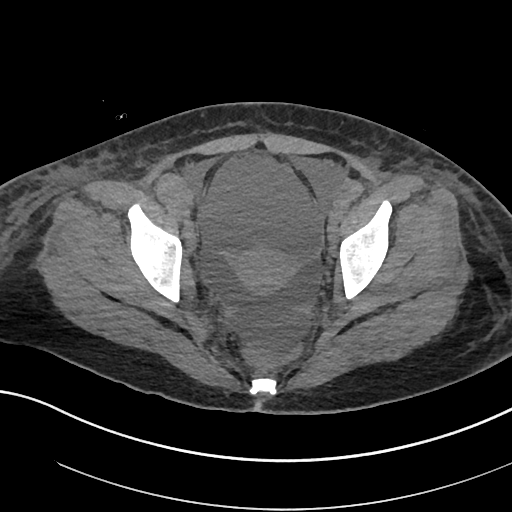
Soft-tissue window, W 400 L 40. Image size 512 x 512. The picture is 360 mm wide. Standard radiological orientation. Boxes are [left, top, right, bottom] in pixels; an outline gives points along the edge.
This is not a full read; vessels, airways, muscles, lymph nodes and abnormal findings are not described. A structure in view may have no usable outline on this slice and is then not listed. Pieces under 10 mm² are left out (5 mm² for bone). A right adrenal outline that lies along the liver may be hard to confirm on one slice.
Pediatric CT, axial slice, girl, 15 years old.
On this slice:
Small intestine: [181, 216, 197, 258]. Rectum: [240, 344, 302, 371]. Uterus and cervix at outline 255,244 287,252 296,256 300,261 300,268 295,276 279,289 265,296 253,295 243,287 223,252 226,247 243,250. Gonads (ovaries): [157, 173, 192, 208]; [334, 177, 363, 206]. Bones at outline 135,204 140,207 154,225 175,236 181,244 179,299 177,301 166,297 148,281 132,255 130,247 131,224 128,211; [250, 379, 275, 394]; outline 385,200 391,206 391,213 387,224 388,245 384,258 369,282 353,297 348,298 345,294 341,270 340,246 347,237 371,220. Skin surface at outline 228,102 289,102 352,114 422,142 482,184 511,212 511,357 446,387 399,401 343,413 274,415 231,413 183,405 135,391 41,349 1,343 1,183 151,122 187,110.